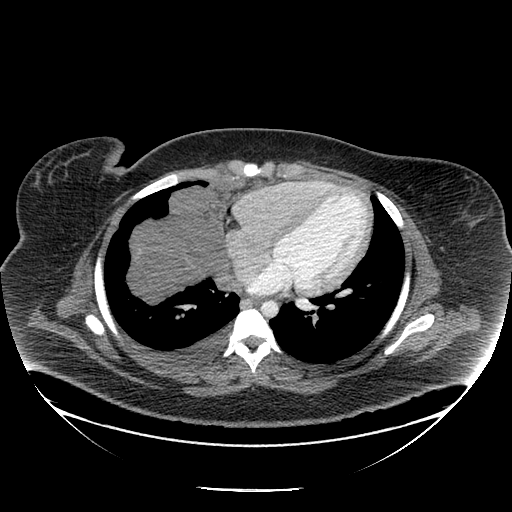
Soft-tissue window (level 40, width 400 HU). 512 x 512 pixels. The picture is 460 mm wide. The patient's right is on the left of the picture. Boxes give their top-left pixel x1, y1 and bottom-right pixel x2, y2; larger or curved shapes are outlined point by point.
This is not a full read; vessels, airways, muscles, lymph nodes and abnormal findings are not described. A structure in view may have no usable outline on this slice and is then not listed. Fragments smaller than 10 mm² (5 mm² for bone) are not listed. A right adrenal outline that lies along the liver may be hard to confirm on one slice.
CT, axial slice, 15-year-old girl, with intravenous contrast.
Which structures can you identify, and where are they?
[{"structure": "right breast", "location": ["outline [92, 137, 121, 140, 123, 150, 116, 165, 133, 170, 137, 179, 84, 238, 55, 250, 39, 250, 27, 245, 20, 238, 16, 215, 17, 193, 27, 172, 51, 150]"]},
{"structure": "right lung", "location": ["outline [168, 189, 171, 191, 167, 213, 143, 219, 132, 228, 127, 239, 129, 264, 124, 281, 130, 294, 149, 306, 157, 306, 209, 279, 225, 298, 231, 294, 237, 297, 238, 311, 220, 328, 189, 345, 156, 349, 131, 337, 117, 321, 105, 286, 105, 258, 111, 238, 128, 210, 139, 200] with a hole [179, 303, 195, 303, 197, 308, 176, 320, 174, 316, 181, 311, 174, 306]"]},
{"structure": "heart", "location": ["outline [317, 179, 351, 186, 368, 198, 372, 225, 370, 242, 364, 254, 344, 281, 330, 291, 279, 297, 245, 293, 237, 282, 226, 246, 226, 227, 234, 203, 243, 193, 259, 186]"]},
{"structure": "vertebral canal", "location": ["x1=245 y1=335 x2=260 y2=347"]},
{"structure": "left lung", "location": ["outline [373, 199, 382, 205, 395, 224, 404, 250, 404, 269, 395, 305, 381, 329, 351, 355, 323, 363, 299, 359, 279, 345, 270, 322, 284, 304, 292, 303, 304, 313, 305, 318, 311, 319, 315, 330, 321, 318, 317, 299, 325, 295, 332, 295, 334, 300, 347, 296, 364, 299, 344, 284, 371, 244, 375, 230] with a hole [328, 302, 336, 306, 329, 312, 323, 307]"]},
{"structure": "left breast", "location": ["outline [379, 158, 453, 162, 474, 171, 491, 186, 500, 203, 511, 247, 511, 272, 503, 287, 483, 292, 459, 281, 440, 258, 411, 209, 382, 183, 346, 166, 351, 160]"]},
{"structure": "bone", "location": ["outline [90, 315, 95, 317, 102, 325, 103, 331, 101, 333, 96, 333, 86, 322, 87, 317]", "outline [99, 261, 104, 298, 108, 313, 116, 331, 115, 333, 103, 317, 96, 296, 94, 282, 95, 270, 97, 263]", "outline [172, 175, 176, 176, 175, 183, 141, 197, 134, 196, 147, 186]", "outline [249, 309, 256, 310, 265, 320, 279, 350, 277, 351, 271, 347, 269, 353, 261, 359, 253, 372, 245, 359, 235, 351, 233, 350, 228, 355, 225, 355, 225, 352, 229, 347, 230, 337, 234, 330, 237, 317, 241, 312] with a hole [251, 334, 266, 339, 266, 341, 263, 342, 254, 353, 250, 353, 248, 349, 239, 341]", "x1=244 y1=164 x2=260 y2=175", "outline [379, 194, 385, 196, 396, 207, 402, 219, 401, 226, 395, 222, 386, 210, 379, 199]", "outline [407, 278, 408, 291, 404, 306, 391, 328, 385, 333, 387, 325, 398, 305]", "outline [427, 314, 431, 314, 434, 317, 432, 324, 428, 328, 421, 331, 413, 331, 406, 336, 390, 353, 385, 352, 390, 346, 398, 340, 405, 328, 411, 322]"]},
{"structure": "body surface (skin)", "location": ["outline [219, 128, 298, 130, 336, 138, 375, 152, 447, 160, 473, 170, 493, 188, 503, 207, 505, 228, 511, 242, 510, 293, 492, 355, 467, 389, 441, 389, 389, 409, 331, 423, 294, 427, 204, 427, 133, 413, 63, 381, 34, 374, 27, 369, 2, 297, 0, 265, 19, 236, 15, 207, 19, 187, 28, 171, 49, 151, 75, 140, 118, 137, 126, 145, 122, 161, 131, 164, 169, 140]", "outline [442, 408, 445, 409, 444, 414, 439, 419, 430, 422, 428, 418, 434, 412]"]}]